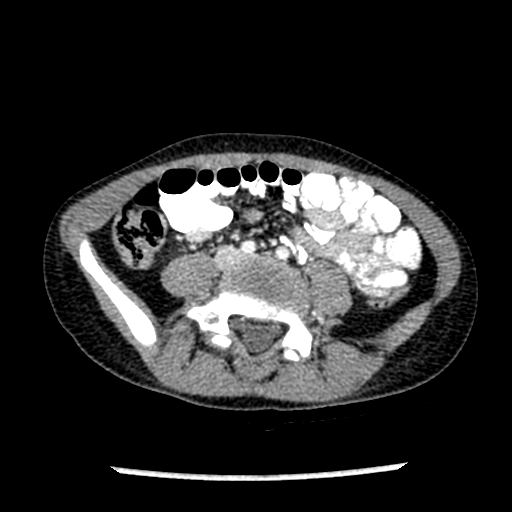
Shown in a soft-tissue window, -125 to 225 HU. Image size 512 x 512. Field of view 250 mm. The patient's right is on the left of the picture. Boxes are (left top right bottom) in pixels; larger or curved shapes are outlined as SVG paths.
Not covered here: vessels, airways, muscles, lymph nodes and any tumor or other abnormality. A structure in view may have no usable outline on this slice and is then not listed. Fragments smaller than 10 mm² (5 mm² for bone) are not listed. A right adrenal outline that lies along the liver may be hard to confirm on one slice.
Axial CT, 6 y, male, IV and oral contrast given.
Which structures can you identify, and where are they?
The large intestine is at outline M148 185L151 187L152 195L164 216L166 233L164 242L151 265L144 269H138L128 264L119 254L112 238L111 228L112 222L122 206L135 192Z; outline M404 284H408L410 288L398 300L387 306L380 308H375L369 305L367 300L370 296H388Z. Small intestine: outline M262 160L308 172L346 174L379 192L406 216L418 233L422 253L417 271L387 293H366L340 263L312 257L299 264L294 253L277 236L260 228L228 227L210 233L179 231L171 225L156 199L157 181L164 170L223 168Z. Bones: outline M85 241L88 243L90 251L102 271L146 315L155 333L154 341L144 344L134 336L115 304L94 277L81 264L80 248Z; outline M224 292L235 294L238 297H247L258 303L263 302L261 304L262 310L272 307L276 313L288 311L295 314L311 337L309 353L304 357L297 349H294L293 351L298 357L297 360L285 356L284 353L290 348L282 342L291 326L276 319V315L270 311L265 317H248L238 313L230 314L227 318L229 332L224 336L230 342L226 346L216 343L213 337L217 333L210 329L203 330L199 322L187 313L193 307L205 306L217 300Z. The skin surface is at outline M218 132L289 134L327 142L399 177L448 215L465 238L473 257L477 306L464 345L444 370L413 389L362 403L303 411H225L193 405L124 381L99 366L77 346L58 321L44 284V244L55 213L70 196L104 176L180 140Z.